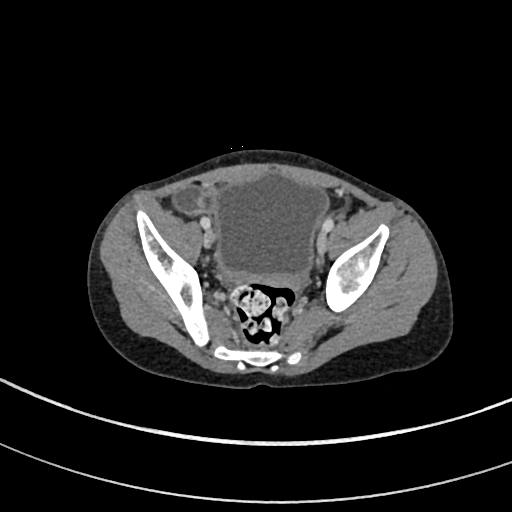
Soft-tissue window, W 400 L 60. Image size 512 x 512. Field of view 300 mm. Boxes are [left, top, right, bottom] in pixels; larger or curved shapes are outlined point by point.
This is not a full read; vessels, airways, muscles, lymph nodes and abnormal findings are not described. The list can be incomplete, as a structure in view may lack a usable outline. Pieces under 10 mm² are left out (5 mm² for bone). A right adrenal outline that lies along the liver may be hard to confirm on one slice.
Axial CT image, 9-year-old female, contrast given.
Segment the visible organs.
- Small intestine: [174, 184, 215, 210]
- Urinary bladder: outline 272,171 315,185 327,196 327,210 315,230 311,265 305,274 289,278 228,271 216,257 216,195 227,184
- Rectum: outline 247,281 291,285 297,290 297,301 285,314 282,333 273,346 250,347 236,329 230,310 230,291 235,285
- Bones: outline 139,211 145,213 162,239 193,268 198,276 202,294 202,313 208,334 208,339 203,345 195,342 179,310 148,263 137,223; outline 220,346 223,346 226,349 233,351 276,352 280,354 280,357 264,365 255,365 243,359 230,360 217,357 214,354 214,352; [288, 353, 300, 363]; outline 381,224 386,226 389,232 371,281 350,305 341,311 334,311 328,305 326,299 326,282 331,267 344,252 369,237
- Skin surface: outline 248,149 276,149 312,156 398,197 416,211 441,249 453,301 451,337 434,360 412,371 347,385 234,390 192,385 151,375 112,348 92,315 86,282 92,240 106,214 126,193 142,184 222,154